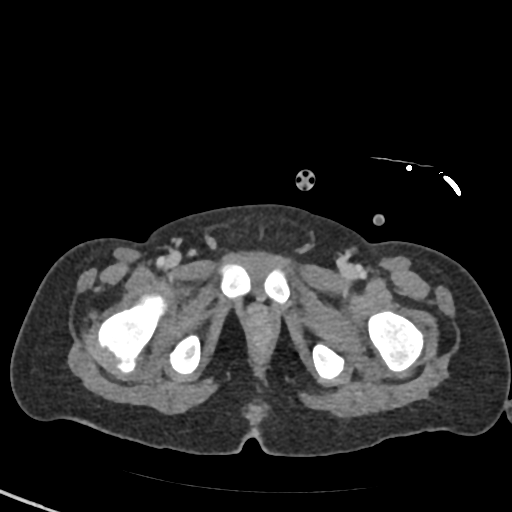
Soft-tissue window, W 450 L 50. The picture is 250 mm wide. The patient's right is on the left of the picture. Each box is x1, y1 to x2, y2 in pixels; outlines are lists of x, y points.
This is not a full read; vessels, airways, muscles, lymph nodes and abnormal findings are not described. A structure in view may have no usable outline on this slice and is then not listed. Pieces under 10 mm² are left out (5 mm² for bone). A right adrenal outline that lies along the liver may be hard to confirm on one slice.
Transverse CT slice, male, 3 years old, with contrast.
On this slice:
[{"structure": "rectum", "location": ["outline [257, 330, 266, 330, 270, 333, 269, 346, 267, 352, 264, 355, 258, 355, 252, 348, 251, 335, 254, 331]"]},
{"structure": "prostate gland", "location": ["outline [253, 304, 260, 304, 266, 307, 270, 314, 268, 323, 263, 327, 254, 327, 248, 321, 247, 312, 249, 307]"]},
{"structure": "upper right femur", "location": ["outline [147, 294, 161, 296, 165, 300, 166, 309, 159, 317, 150, 337, 135, 357, 133, 368, 129, 371, 123, 371, 117, 366, 121, 359, 107, 346, 101, 345, 99, 331, 108, 318, 132, 308]"]},
{"structure": "upper left femur", "location": ["outline [384, 312, 390, 312, 407, 320, 421, 335, 422, 345, 418, 356, 407, 367, 398, 371, 388, 366, 369, 334, 370, 318]"]},
{"structure": "remaining bones", "location": ["outline [190, 336, 194, 336, 199, 342, 199, 360, 197, 365, 191, 372, 181, 373, 172, 366, 170, 362, 170, 356, 179, 343]", "outline [230, 265, 236, 265, 241, 267, 246, 272, 249, 278, 248, 290, 234, 297, 228, 296, 222, 290, 223, 270, 225, 267]", "outline [274, 271, 278, 271, 283, 275, 289, 291, 287, 298, 283, 302, 279, 302, 271, 297, 266, 292, 264, 286, 266, 279]", "outline [318, 345, 325, 346, 339, 356, 343, 361, 342, 369, 337, 375, 332, 378, 323, 377, 319, 374, 315, 367, 313, 351, 314, 348]"]},
{"structure": "body surface (skin)", "location": ["outline [246, 204, 282, 204, 300, 208, 376, 241, 410, 242, 430, 248, 464, 268, 485, 295, 510, 343, 510, 419, 473, 435, 442, 431, 417, 433, 333, 455, 288, 457, 269, 453, 252, 444, 223, 455, 197, 455, 135, 443, 72, 421, 39, 419, 20, 406, 10, 380, 14, 344, 40, 283, 61, 256, 91, 240, 123, 238, 134, 241, 191, 214]"]}]